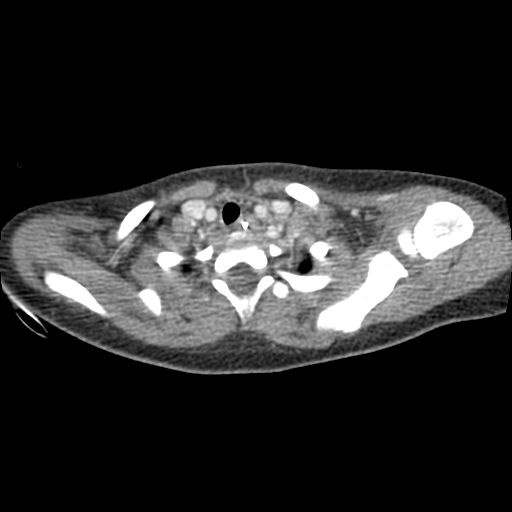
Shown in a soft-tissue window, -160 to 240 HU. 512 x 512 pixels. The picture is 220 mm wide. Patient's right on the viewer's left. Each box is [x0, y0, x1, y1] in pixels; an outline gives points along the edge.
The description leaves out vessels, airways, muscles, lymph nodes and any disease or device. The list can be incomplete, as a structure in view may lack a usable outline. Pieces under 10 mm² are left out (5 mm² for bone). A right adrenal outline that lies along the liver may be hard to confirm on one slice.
Axial CT, boy aged 2, IV and oral contrast given.
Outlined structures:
Spinal canal: [228, 264, 257, 292]
Esophagus: [237, 215, 256, 232]
Bones: outline 50,273 58,274 77,282 88,291 105,312 100,313 94,311 86,305 52,289 46,282 46,277; outline 150,201 153,204 140,221 125,236 122,238 118,237 118,231 121,223 129,212 137,206; [139, 289, 160, 314]; [157, 252, 182, 271]; [196, 246, 213, 260]; outline 264,276 270,276 273,279 272,283 259,294 251,311 248,308 242,311 243,316 238,312 228,298 221,293 212,283 212,281 215,279 222,280 226,284 230,292 237,298 241,300 244,298 249,299 254,295 257,290 257,285; [214, 246, 266, 273]; [271, 246, 279, 254]; [273, 282, 287, 297]; outline 280,272 287,272 298,276 323,275 328,276 330,280 319,289 303,292 294,289 289,282 279,273; [286, 183, 318, 207]; [310, 242, 330, 263]; outline 385,251 389,252 402,265 407,275 396,281 393,289 363,317 356,329 344,331 319,327 317,322 320,314 357,290 366,280 371,258; outline 437,202 449,202 461,208 472,221 471,235 433,258 426,258 419,252 414,256 405,253 400,246 398,236 404,230 407,230 412,235 426,208
Skin surface: outline 248,162 416,171 460,178 492,190 510,209 510,301 488,317 447,325 369,353 282,371 214,375 167,369 105,351 32,319 1,294 1,225 19,212 53,200 127,188 191,168